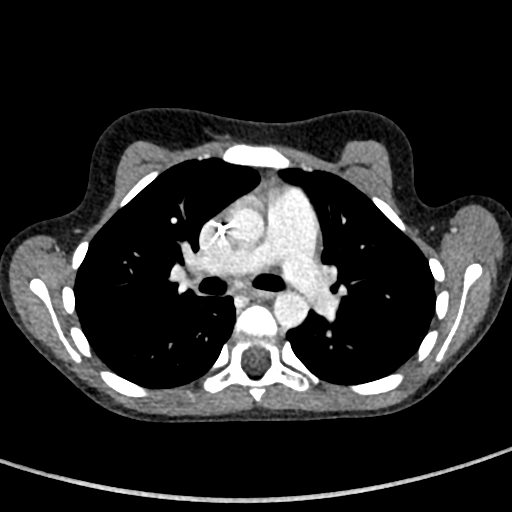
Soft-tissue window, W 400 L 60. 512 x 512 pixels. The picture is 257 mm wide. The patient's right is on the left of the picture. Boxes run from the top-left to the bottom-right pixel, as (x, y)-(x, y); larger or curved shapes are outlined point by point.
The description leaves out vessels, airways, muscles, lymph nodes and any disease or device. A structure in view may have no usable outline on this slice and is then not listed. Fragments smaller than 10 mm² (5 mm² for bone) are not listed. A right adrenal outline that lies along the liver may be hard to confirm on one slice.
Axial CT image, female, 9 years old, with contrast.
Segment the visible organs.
Right lung: outline (193, 160) (220, 160) (255, 173) (255, 184) (250, 189) (202, 223) (195, 247) (186, 237) (174, 240) (180, 254) (172, 256) (164, 279) (176, 286) (178, 297) (187, 292) (198, 298) (229, 297) (233, 305) (233, 324) (215, 360) (200, 375) (178, 385) (149, 387) (123, 377) (98, 354) (84, 332) (74, 289) (78, 271) (96, 235) (159, 176) with a hole (182, 189) (188, 195) (184, 205) (188, 217) (186, 222) (181, 219) (174, 203) (181, 199) with a hole (123, 257) (130, 261) (133, 276) (126, 266) (120, 265). Spinal canal at (241, 346)-(270, 376). Esophagus: (245, 289)-(264, 299). Thymus at outline (264, 168) (273, 169) (277, 174) (277, 181) (269, 189) (264, 201) (260, 199) (254, 192) (254, 190) (262, 180) (259, 170). The left lung is at outline (289, 170) (300, 170) (306, 174) (324, 172) (352, 186) (421, 253) (427, 263) (435, 298) (427, 328) (415, 350) (380, 377) (358, 383) (329, 381) (309, 369) (292, 348) (288, 333) (304, 326) (313, 313) (325, 321) (327, 326) (323, 338) (328, 341) (327, 349) (332, 351) (340, 305) (350, 297) (348, 287) (372, 277) (368, 275) (345, 283) (341, 280) (338, 264) (323, 259) (324, 232) (320, 208) (306, 185) (284, 176) with a hole (327, 201) (332, 204) (331, 221) (325, 209) with a hole (341, 209) (348, 218) (344, 226) (339, 221) with a hole (381, 239) (385, 241) (375, 249) (368, 246) (359, 255) (355, 253) (360, 243). Skeleton: outline (35, 278) (41, 280) (44, 283) (61, 332) (69, 345) (80, 357) (80, 360) (78, 362) (72, 358) (60, 339) (46, 304) (39, 296) (30, 289) (30, 282); (62, 287)-(74, 313); (71, 327)-(90, 356); (72, 242)-(87, 268); outline (102, 372) (112, 373) (136, 385) (141, 388) (145, 394) (142, 396) (128, 396) (120, 393) (109, 386) (104, 381) (101, 376); outline (152, 172) (157, 173) (155, 177) (126, 203) (121, 205) (122, 200) (130, 190) (142, 178); outline (261, 341) (275, 346) (278, 350) (280, 363) (307, 379) (309, 383) (308, 387) (304, 390) (297, 390) (276, 381) (258, 387) (264, 390) (258, 400) (250, 393) (250, 390) (254, 387) (251, 385) (231, 383) (216, 392) (205, 389) (205, 381) (223, 371) (230, 364) (232, 350) (239, 342) (250, 342) (241, 353) (240, 366) (242, 370) (250, 380) (259, 381) (272, 364) (270, 351) (260, 343); (214, 345)-(228, 367); (223, 145)-(288, 168); (236, 305)-(277, 336); outline (286, 342) (289, 343) (294, 355) (305, 368) (317, 379) (316, 382) (306, 373) (286, 363) (282, 359) (282, 349); outline (395, 374) (398, 374) (402, 377) (400, 382) (394, 388) (384, 392) (376, 394) (361, 394) (355, 391) (352, 387) (373, 382); outline (375, 197) (386, 203) (391, 208) (402, 222) (404, 226) (403, 229) (398, 227) (376, 205) (373, 200) (373, 198); (419, 331)-(437, 360); (429, 258)-(444, 281); outline (473, 263) (479, 264) (482, 269) (482, 272) (469, 286) (465, 295) (463, 310) (457, 327) (442, 358) (439, 361) (437, 361) (436, 357) (446, 340) (459, 311) (463, 293) (465, 271); (436, 291)-(448, 318). The outer skin contour is at outline (159, 107) (187, 108) (267, 122) (362, 110) (392, 121) (409, 143) (415, 185) (426, 201) (440, 204) (479, 195) (510, 209) (510, 293) (486, 333) (428, 395) (405, 409) (385, 415) (300, 421) (165, 423) (125, 417) (93, 401) (29, 342) (1, 307) (1, 247) (25, 228) (59, 216) (77, 204) (86, 187) (94, 148) (109, 125) (130, 112).